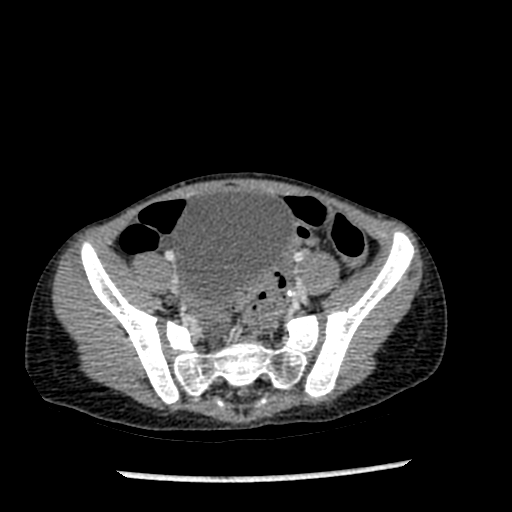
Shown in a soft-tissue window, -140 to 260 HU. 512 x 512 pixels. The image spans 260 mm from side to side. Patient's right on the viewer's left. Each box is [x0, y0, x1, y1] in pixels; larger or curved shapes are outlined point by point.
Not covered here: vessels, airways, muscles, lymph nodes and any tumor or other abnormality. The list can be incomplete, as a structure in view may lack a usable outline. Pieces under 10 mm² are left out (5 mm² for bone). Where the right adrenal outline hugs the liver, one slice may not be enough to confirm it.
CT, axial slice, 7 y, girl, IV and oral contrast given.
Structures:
- Small intestine: outline 169,197 188,198 185,208 169,236 169,247 156,252 143,253 130,259 121,256 114,247 114,239 122,227 147,203
- Large intestine: outline 281,194 313,194 355,220 366,235 367,258 359,266 348,265 340,258 326,233 314,229 312,231 318,243 310,246 301,241 293,252 292,296 279,325 268,335 254,335 242,316 226,304 272,270 284,256 292,236 293,215
- Urinary bladder: outline 223,191 260,192 280,201 291,218 290,236 277,261 228,299 194,302 180,282 171,239 193,198
- Bones: outline 86,242 93,248 108,277 127,302 156,318 155,326 161,350 178,393 178,398 174,402 167,403 157,393 126,329 92,289 81,257 82,247; outline 304,316 315,316 317,340 310,350 302,353 306,363 298,379 288,389 276,387 269,374 262,372 242,385 235,385 222,375 217,375 198,395 193,395 175,373 175,359 185,351 170,345 166,334 169,321 187,329 195,353 213,356 235,344 255,344 273,352 280,350 289,337 287,323; outline 396,232 404,234 413,247 408,266 356,328 333,387 323,395 317,397 310,395 305,386 325,340 327,317 333,312 347,311 369,289 390,254
- Skin surface: outline 224,172 261,172 291,178 388,214 408,225 431,255 445,295 447,337 443,356 434,372 417,385 340,419 244,431 143,430 97,419 48,400 28,370 25,336 34,290 54,253 71,235 88,224 145,202 189,178